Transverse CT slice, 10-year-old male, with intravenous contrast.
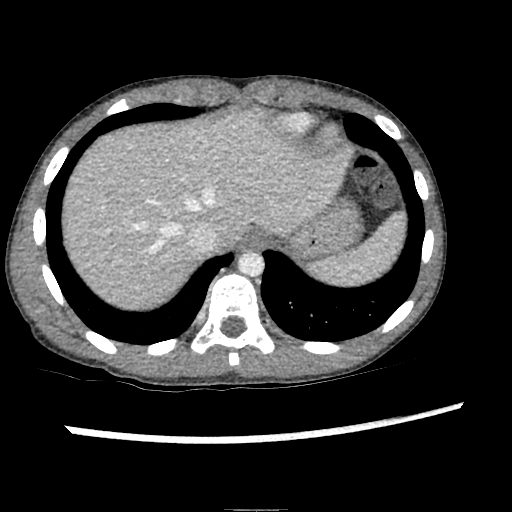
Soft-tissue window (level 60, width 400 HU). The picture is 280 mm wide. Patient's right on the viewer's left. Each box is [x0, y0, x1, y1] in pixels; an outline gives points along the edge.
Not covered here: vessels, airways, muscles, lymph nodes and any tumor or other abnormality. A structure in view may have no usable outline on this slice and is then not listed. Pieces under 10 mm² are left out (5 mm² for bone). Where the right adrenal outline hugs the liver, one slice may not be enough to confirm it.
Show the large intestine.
At [350, 151, 399, 209].
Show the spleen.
Outline 397,211 405,213 405,233 397,256 382,274 358,285 339,285 319,280 307,272 306,263 355,248 367,240 390,215.
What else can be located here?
Spinal canal: [220, 315, 245, 338]
Right lung: outline 149,104 174,104 195,109 196,113 120,125 99,134 83,150 67,176 59,212 61,245 69,265 84,286 104,304 122,312 146,314 169,304 205,262 227,254 232,259 211,278 201,306 178,335 154,343 130,343 91,329 70,306 48,258 46,203 50,187 70,151 99,122 113,114
Left lung: outline 349,114 370,120 399,147 409,165 423,209 419,270 406,299 374,329 336,341 301,339 287,333 264,304 261,287 266,267 263,254 267,250 282,254 318,284 349,290 373,284 389,274 400,259 408,237 410,218 398,178 377,149 361,145 347,135 344,120
Heart: outline 284,111 310,112 322,120 335,120 340,134 339,145 325,156 314,157 284,143 274,136 265,125 265,120 269,116
Esophagus: [245, 230, 266, 250]
Liver: outline 243,105 274,110 263,120 266,130 283,144 310,158 325,158 345,143 354,146 335,197 289,235 277,235 255,225 232,248 223,252 214,249 223,228 215,223 194,222 186,231 187,244 193,253 204,256 166,301 146,309 125,309 104,300 75,267 66,250 62,231 66,190 86,151 96,139 116,130 145,124 184,122
Stomach: outline 341,196 353,201 357,207 361,220 359,240 354,245 334,253 312,259 300,257 292,249 291,241 293,236
Skeleton: [33, 208, 45, 244]; outline 43,265 48,267 55,278 61,292 63,300 62,303 59,303 55,299 46,285 42,274; outline 64,147 67,148 67,153 61,166 53,178 47,184 45,184 44,174 46,168 55,154; outline 89,331 99,334 110,341 116,349 115,352 107,353 97,348 86,337 86,333; [107, 99, 128, 114]; [148, 340, 175, 355]; outline 226,275 240,276 246,279 254,289 260,323 274,346 269,353 264,353 249,344 236,348 215,343 203,353 192,349 192,342 209,316 211,288 with a hole 233,314 244,318 247,329 238,337 229,338 220,331 219,327 223,317; [229, 352, 239, 365]; [303, 342, 339, 354]; outline 378,115 391,120 395,124 400,133 399,138 396,139 392,137 380,127 375,119 375,117; outline 410,300 413,302 413,305 409,313 390,330 386,332 383,331 385,323 392,314 401,305; [414, 171, 428, 199]; [422, 230, 434, 262]
Outer skin contour: outline 190,74 232,78 289,75 346,86 389,110 420,147 433,173 443,207 446,234 443,275 424,316 374,362 344,377 303,385 165,387 117,377 70,361 43,346 30,331 8,288 3,256 16,207 43,151 68,121 109,92 142,80